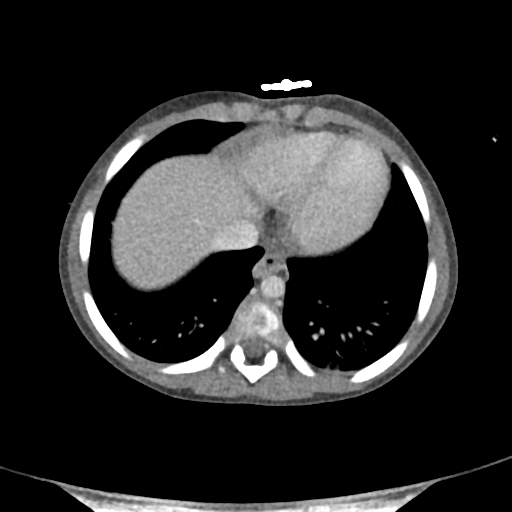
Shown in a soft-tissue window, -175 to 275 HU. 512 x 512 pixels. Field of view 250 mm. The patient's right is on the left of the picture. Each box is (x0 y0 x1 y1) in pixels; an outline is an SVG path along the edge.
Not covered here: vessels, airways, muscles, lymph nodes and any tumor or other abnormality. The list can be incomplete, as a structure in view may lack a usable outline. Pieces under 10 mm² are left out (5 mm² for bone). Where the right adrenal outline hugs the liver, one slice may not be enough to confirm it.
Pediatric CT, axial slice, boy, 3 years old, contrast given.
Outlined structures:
Right lung: outline M192 119L239 122L243 128L206 154L164 159L137 179L122 199L113 222L112 256L117 270L133 286L151 290L175 281L214 252L259 246L263 254L252 270L253 286L237 307L226 330L214 343L191 359L162 363L134 353L114 334L93 298L87 268L95 211L106 185L146 142L166 128Z; about 41.4 cm² on this slice. The liver is at outline M184 155H214L234 161L241 183L262 203L264 215L258 221L233 219L221 223L213 230L203 254L184 271L161 286L139 287L123 275L114 256L116 217L129 191L146 171L163 160Z; about 30.5 cm² on this slice. Heart: outline M296 130L359 134L379 149L386 165L385 192L371 225L353 241L325 253L305 254L297 250L286 230L284 210L253 192L240 175V161L247 151L270 136Z; about 31.6 cm² on this slice. Spinal canal at (242 337 268 357). Esophagus: (254 255 282 276); about 1.0 cm² on this slice. Left lung: outline M394 167L405 179L427 238L425 273L413 317L397 342L365 365L345 368L326 357L315 361L307 359L284 324V304L290 280L288 263L293 258L325 260L358 246L372 231L384 207L392 189Z with a hole M356 324L368 327L374 333L373 336L362 335L366 351L355 331Z with a hole M320 325L326 329V335L314 342L309 335Z with a hole M348 329L354 334V340L344 344L339 332Z; about 37.2 cm² on this slice. Skeleton at (80 212 93 259); outline M86 294H88L91 297L104 322L120 344L124 351L123 354L112 347L95 327L86 308L84 300V296Z; outline M135 139L140 140L138 147L129 158L110 177H108V169L116 155L124 146Z; outline M221 338L223 340V347L209 366L197 371L187 373H167L165 371V369L170 366L196 358L207 351Z; outline M237 346L240 348L243 354V360L246 365H261L264 362L266 355L271 351H273L276 354L277 361L270 370L256 380L251 381L237 368L232 361L231 354L234 348Z; (259 306 277 334); (286 343 311 375); outline M401 344L405 345L403 351L398 358L384 370L373 377L363 381H355L353 379L356 373L377 361Z; outline M405 166L413 172L421 185L427 203V218L424 217L420 210L410 188L403 170Z; outline M431 264L435 266V288L429 307L425 315L422 318H420L418 314L420 299L424 287L426 274Z. Outer skin contour at outline M208 90H227L262 99L320 95L351 98L382 114L407 139L425 165L441 195L451 224L457 251V285L449 312L437 334L413 361L386 383L355 397L311 405L191 401L157 391L127 375L101 355L80 330L62 289L58 252L66 216L82 181L100 155L145 112L173 98Z.